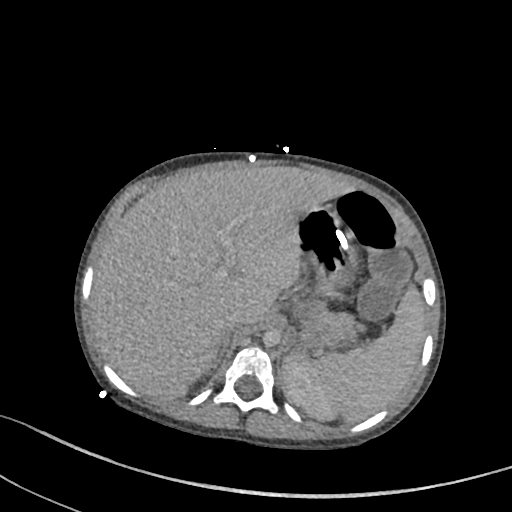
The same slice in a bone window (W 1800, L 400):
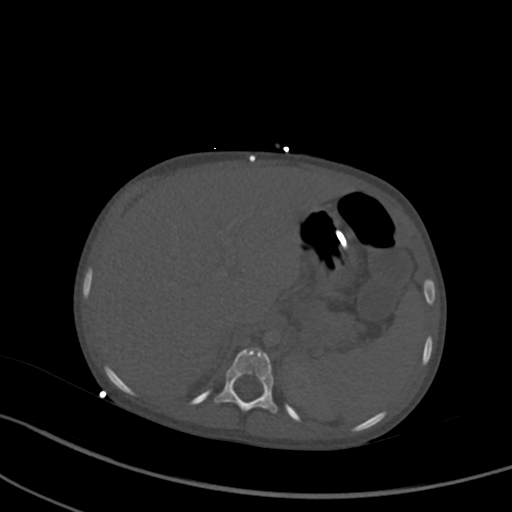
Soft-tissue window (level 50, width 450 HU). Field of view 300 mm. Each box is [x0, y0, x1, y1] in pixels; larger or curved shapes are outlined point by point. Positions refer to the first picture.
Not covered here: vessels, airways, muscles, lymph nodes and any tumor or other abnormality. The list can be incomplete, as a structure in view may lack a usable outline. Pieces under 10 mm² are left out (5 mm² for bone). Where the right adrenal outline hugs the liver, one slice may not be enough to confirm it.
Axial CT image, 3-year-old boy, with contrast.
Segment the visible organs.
Spinal canal: outline 244,375 256,376 261,382 261,392 257,397 253,399 243,399 236,393 235,381 239,377. Liver at outline 244,166 302,168 355,189 317,203 296,218 293,235 299,270 295,281 277,296 257,321 225,328 215,358 186,393 169,401 145,399 114,371 98,342 91,296 102,250 126,210 158,184 187,172. Spleen: outline 412,283 421,297 424,310 424,338 415,367 388,404 348,424 334,401 320,361 330,353 360,352 379,339 394,323 400,302. The stomach is at outline 319,206 327,207 334,214 351,239 355,251 356,278 349,296 340,306 334,306 312,293 310,288 312,267 300,251 296,239 298,219 308,210. Pancreas: outline 300,295 311,296 335,312 351,312 367,328 366,333 354,343 337,349 314,350 308,348 304,344 289,312 292,300. Large intestine at outline 361,189 380,199 392,213 404,248 413,262 412,273 393,309 378,322 363,319 357,313 359,288 371,276 367,253 334,209 337,198. Right adrenal gland: outline 229,328 231,330 231,334 225,350 214,371 209,375 209,372 220,353 225,334. The left kidney is at outline 295,351 306,352 318,362 338,413 336,419 330,421 313,419 292,401 282,380 280,365 286,354. Skeleton: [83, 270, 91, 295]; outline 107,367 111,369 130,389 131,393 123,391 110,380 105,370; [192, 391, 209, 404]; outline 246,348 257,348 264,352 269,358 273,378 271,398 276,406 275,412 263,407 253,407 243,410 236,403 231,401 215,401 215,398 225,386 228,369 236,356 with a hole 242,374 256,375 263,386 263,393 258,398 249,402 240,399 233,389 234,382; [286, 406, 299, 420]; [354, 412, 384, 431]; [422, 337, 431, 363]; [424, 280, 435, 303]. Outer skin contour at outline 275,151 343,164 390,185 418,215 439,266 445,295 445,330 435,374 422,397 399,422 377,437 352,447 265,447 195,435 138,415 103,393 78,337 74,288 80,258 99,215 125,185 153,166 179,156 203,152.